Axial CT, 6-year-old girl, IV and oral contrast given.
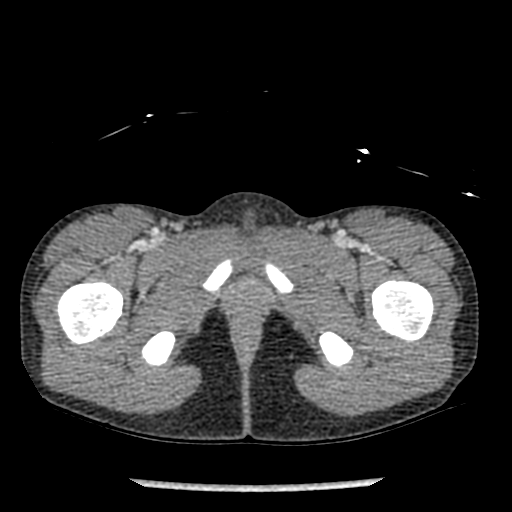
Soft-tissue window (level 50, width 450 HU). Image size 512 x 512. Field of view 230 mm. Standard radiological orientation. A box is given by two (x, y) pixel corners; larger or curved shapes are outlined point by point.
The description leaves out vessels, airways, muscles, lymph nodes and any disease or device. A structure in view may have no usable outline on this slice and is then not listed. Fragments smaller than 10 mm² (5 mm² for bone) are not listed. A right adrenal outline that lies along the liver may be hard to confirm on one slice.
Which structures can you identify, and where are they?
- Right proximal femur: outline (78, 285) (107, 285) (120, 295) (121, 311) (118, 318) (105, 331) (88, 341) (75, 341) (71, 338) (65, 331) (61, 320) (61, 298) (66, 292)
- Left proximal femur: outline (388, 282) (414, 283) (427, 292) (432, 312) (424, 333) (419, 337) (409, 338) (392, 333) (384, 329) (377, 321) (373, 301) (374, 293)
- Other bones: (142, 331)-(174, 365); (203, 260)-(231, 292); (266, 264)-(293, 292); (319, 331)-(353, 366)
- Skin surface: outline (239, 192) (264, 194) (306, 214) (322, 214) (362, 205) (403, 206) (423, 211) (447, 228) (462, 248) (473, 273) (479, 329) (473, 364) (441, 406) (406, 425) (344, 442) (301, 446) (255, 442) (204, 445) (155, 441) (122, 433) (69, 415) (46, 399) (24, 361) (19, 319) (24, 272) (46, 232) (68, 214) (97, 204) (141, 204) (187, 213)